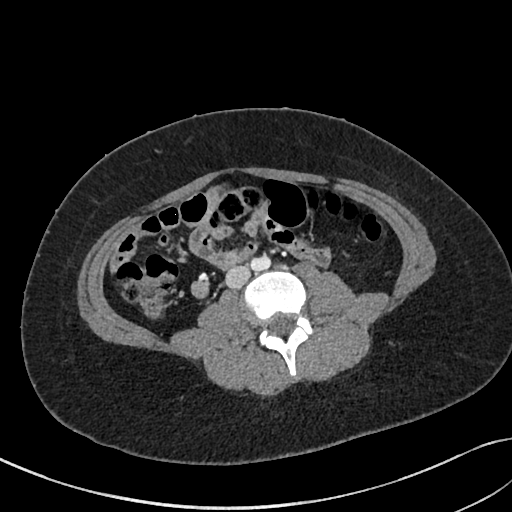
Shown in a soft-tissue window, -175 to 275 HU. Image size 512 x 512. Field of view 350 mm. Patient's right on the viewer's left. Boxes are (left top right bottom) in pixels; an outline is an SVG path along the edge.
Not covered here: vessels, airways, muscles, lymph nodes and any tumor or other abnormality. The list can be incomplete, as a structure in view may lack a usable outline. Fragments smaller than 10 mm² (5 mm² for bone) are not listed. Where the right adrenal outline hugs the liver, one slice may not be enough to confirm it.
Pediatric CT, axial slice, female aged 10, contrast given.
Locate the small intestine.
Outline M213 185L217 198L206 223L212 230L222 225L233 229L229 236L214 242L218 250L240 248L248 239L240 231L244 221L263 206L264 215L270 221L291 230L308 245L329 246L332 251L329 267L324 269L310 260L298 259L259 231L255 236L258 247L252 257L224 271L190 251L187 237L191 231L180 224L169 231L167 246L157 241L156 234L139 238L136 255L123 259L110 272L113 251L138 223L155 212L207 191Z.
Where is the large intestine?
Outline M152 252L169 258L179 267L177 283L170 290L166 299V313L163 317L155 320L146 316L138 305L128 302L122 297L119 291V283L114 276L117 268L124 262L133 261L143 266L146 255Z; outline M265 179L286 180L308 188L333 192L339 195L343 202L354 203L358 207V213L354 219L346 220L324 209H313L302 224L289 228L267 215L265 199L236 221L210 226L208 219L219 198V182L230 181L237 186H260Z; outline M367 212H372L375 214L381 223L383 232L380 238L375 242L369 241L363 235L360 229V221L362 216Z.
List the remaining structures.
- Bones: outline M278 271L288 273L300 282L305 292V299L298 313L276 311L268 318L262 319L258 317L253 308L246 301L245 291L247 286L262 274Z; outline M299 317L305 318L308 321L312 331L307 335V338L302 341L296 348V372L294 375H292L290 373L284 357L276 349H271L263 344L260 341V335L265 330L268 336L278 337L284 343H286L293 331L299 326L297 324Z
- Skin surface: outline M239 108H297L360 126L425 166L482 218L511 267L510 358L482 388L457 405L416 421L317 451L233 467H190L142 459L92 441L62 424L48 411L26 369L20 322L28 276L58 206L94 164L122 144L191 116Z